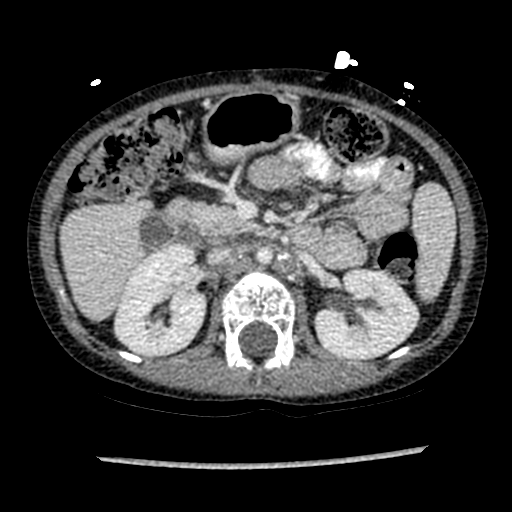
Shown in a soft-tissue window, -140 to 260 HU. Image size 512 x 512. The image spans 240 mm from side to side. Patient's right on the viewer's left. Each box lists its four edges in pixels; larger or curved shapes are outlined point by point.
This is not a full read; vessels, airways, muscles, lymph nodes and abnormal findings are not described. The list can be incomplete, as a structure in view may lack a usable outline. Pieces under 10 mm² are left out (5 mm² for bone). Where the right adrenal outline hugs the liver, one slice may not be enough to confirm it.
Pediatric CT, axial slice, female, 5 years old, IV and oral contrast given.
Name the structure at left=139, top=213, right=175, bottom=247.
Gallbladder.
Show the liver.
Outline (140, 199) (149, 200) (152, 207) (138, 223) (139, 261) (120, 287) (104, 319) (89, 321) (80, 312) (64, 274) (60, 246) (62, 224) (70, 210) (82, 204).
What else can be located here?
Spinal canal: left=241, top=324, right=274, bottom=356
Spleen: outline (430, 181) (442, 187) (451, 198) (456, 214) (457, 238) (438, 293) (432, 299) (424, 301) (418, 290) (419, 253) (411, 224) (411, 207) (417, 187)
Stomach: outline (242, 90) (264, 90) (287, 97) (299, 109) (299, 127) (289, 141) (276, 148) (244, 157) (212, 161) (205, 156) (202, 148) (204, 111) (212, 104)
Pancreas: left=248, top=155, right=303, bottom=191
Duodenum: left=168, top=198, right=233, bottom=230; left=288, top=225, right=366, bottom=267
Small intestine: outline (299, 139) (311, 140) (331, 160) (345, 165) (358, 165) (390, 156) (398, 156) (408, 162) (411, 167) (410, 193) (407, 213) (401, 224) (374, 235) (367, 235) (358, 228) (349, 212) (348, 198) (329, 183) (299, 169) (286, 155) (286, 147)
Large intestine: outline (172, 107) (182, 110) (189, 125) (180, 172) (174, 181) (117, 201) (77, 200) (66, 194) (70, 174) (99, 136) (132, 116); outline (340, 105) (365, 110) (377, 115) (385, 122) (388, 135) (381, 151) (358, 162) (344, 161) (334, 153) (326, 138) (325, 121) (328, 114); left=375, top=229, right=416, bottom=281
Right kidney: outline (173, 245) (187, 246) (199, 256) (194, 283) (205, 298) (201, 323) (193, 340) (183, 349) (160, 356) (141, 355) (129, 349) (114, 332) (112, 322) (118, 295) (125, 281) (144, 260)
Left kidney: outline (355, 269) (369, 270) (391, 278) (410, 297) (417, 311) (417, 323) (409, 336) (393, 349) (374, 357) (356, 359) (335, 355) (324, 347) (317, 331) (316, 316) (321, 309) (333, 307) (353, 319) (357, 317) (356, 309) (366, 303) (353, 295) (343, 283) (345, 274)
Bones: left=119, top=352, right=140, bottom=362; outline (251, 274) (276, 278) (293, 301) (291, 327) (293, 354) (287, 365) (281, 364) (279, 367) (271, 368) (266, 366) (275, 355) (278, 335) (270, 324) (256, 318) (240, 330) (237, 338) (241, 356) (251, 367) (248, 369) (245, 366) (228, 365) (223, 301) (238, 283); left=390, top=347, right=408, bottom=358
Skin surface: outline (284, 67) (346, 74) (402, 101) (434, 127) (466, 164) (481, 195) (487, 221) (485, 277) (475, 317) (466, 336) (443, 364) (407, 387) (358, 401) (321, 406) (173, 399) (127, 387) (90, 371) (57, 341) (38, 308) (30, 282) (26, 245) (28, 214) (35, 188) (46, 166) (84, 123) (143, 88) (200, 72)